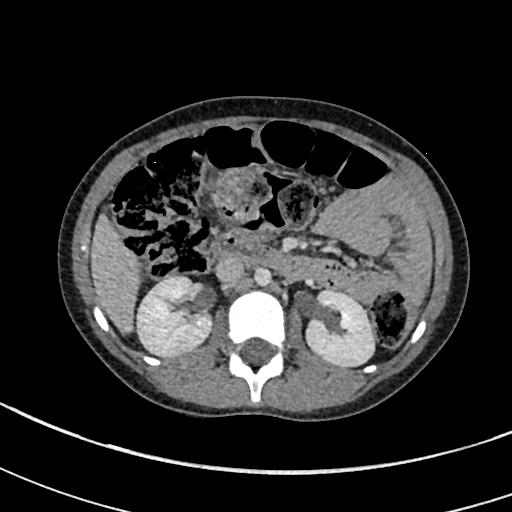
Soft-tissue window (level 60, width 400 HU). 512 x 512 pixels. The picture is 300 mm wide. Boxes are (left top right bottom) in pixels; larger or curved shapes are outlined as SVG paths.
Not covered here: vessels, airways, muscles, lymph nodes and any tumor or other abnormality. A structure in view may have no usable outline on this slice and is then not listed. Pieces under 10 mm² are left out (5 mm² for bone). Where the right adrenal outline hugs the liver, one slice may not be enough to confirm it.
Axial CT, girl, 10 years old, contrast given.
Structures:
Liver: outline M100 212L106 215L116 237L139 267V286L133 307V331L128 335L123 334L113 323L100 303L94 287L90 256L94 227Z; about 13.3 cm² on this slice
Large intestine: outline M270 119L295 121L337 134L381 158L387 163L388 171L380 180L355 190L345 189L316 175L313 183L321 202L313 219L303 230L283 231L270 241L225 229L210 194L206 192L199 201V210L213 224L207 245L210 272L204 275L172 273L153 282L122 242L105 211V203L118 180L143 155L184 134L222 123Z; (368 288 414 351); about 97.8 cm² on this slice
Right kidney: outline M173 275H183L193 283L202 284L190 301L179 302L173 309L188 310L192 314L207 312L212 317V328L193 349L176 357H159L147 351L140 342L136 331V312L146 293L159 281Z; about 15.4 cm² on this slice
Duodenum: outline M225 232H231L251 238L279 250L285 256L281 267L277 271L261 265L249 267L236 257H229L222 261L215 260L210 253V246L217 236Z; about 6.2 cm² on this slice
Spinal canal: (240 337 271 365)
Small intestine: outline M391 171L416 199L431 234L430 282L425 301L417 312L412 297L400 287L379 289L365 306L343 290L316 285L308 278L288 281L278 275L288 254L334 259L352 271L381 269L384 265L382 256L364 253L337 239L315 233L311 228L335 195L373 186Z; about 38.9 cm² on this slice
Left kidney: outline M324 290L341 292L355 300L365 310L375 342V350L365 363L354 367L335 365L317 355L306 342V327L312 319H318L335 335L342 331L341 316L334 309L320 304L316 298Z; about 12.2 cm² on this slice
Skeleton: (94 308 108 330); (144 357 159 365); (229 292 284 347); outline M279 353L282 359L281 371L279 374L268 378L263 383L259 393V400L255 402L253 401L251 398V390L247 381L243 377L233 374L230 370L231 355L235 354L254 374H256L263 366L268 364L272 358Z; (364 366 375 371); (412 322 425 341)
Outer skin contour: outline M227 96L320 100L369 116L407 140L430 162L457 206L469 251V281L461 315L433 358L398 391L365 411L320 424H304L265 415L201 418L174 413L128 387L91 349L68 313L58 277V238L66 206L83 176L105 150L139 126L176 108Z